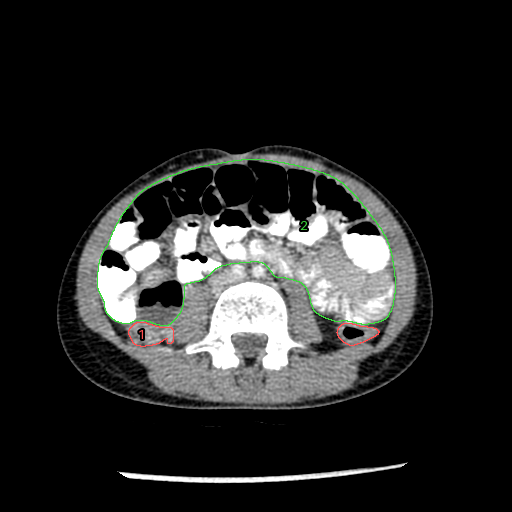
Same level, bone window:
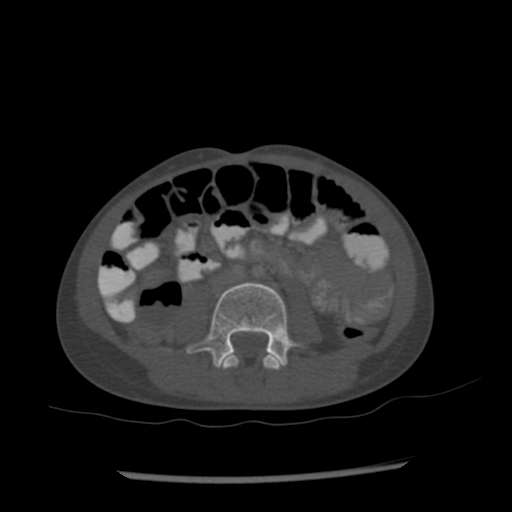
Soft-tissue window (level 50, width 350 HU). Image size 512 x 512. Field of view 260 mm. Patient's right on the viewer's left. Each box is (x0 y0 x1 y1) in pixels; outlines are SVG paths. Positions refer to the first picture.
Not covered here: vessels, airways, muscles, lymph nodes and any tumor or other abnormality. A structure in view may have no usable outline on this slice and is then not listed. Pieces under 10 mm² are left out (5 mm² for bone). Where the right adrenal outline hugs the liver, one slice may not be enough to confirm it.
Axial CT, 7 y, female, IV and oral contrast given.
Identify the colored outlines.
1: large intestine
2: small intestine
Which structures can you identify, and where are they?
[{"structure": "small intestine", "location": ["outline M241 159L272 160L317 170L342 182L358 198L381 228L392 255L395 293L391 311L385 319L361 324L325 318L313 310L308 292L300 282L276 277L257 261L222 265L205 278L187 283L181 311L168 325L145 320L121 323L106 313L97 288L99 259L120 216L136 195L151 184L183 170Z"], "area": "89.1 cm²"},
{"structure": "large intestine", "location": ["outline M136 322H146L160 327H171L173 329V341L171 343H167L166 338L159 343L152 345L140 346L134 344L128 334V330Z", "outline M343 323H352L360 326L373 327L376 328L379 332L375 336L363 342L354 345H349L343 342L338 337L336 332L338 327Z"], "area": "4.0 cm²"},
{"structure": "bones", "location": ["outline M244 282L261 283L278 293L286 310L287 334L292 341L300 344L288 349L287 363L278 369L266 368L263 364L262 359L267 354L265 349L268 336L261 332H236L230 336L234 354L239 361L236 366L224 369L216 367L209 351H186L188 346L201 342L210 332L212 315L220 295L228 288Z"]},
{"structure": "skin surface", "location": ["outline M271 146L308 150L356 174L387 198L410 227L425 258L433 303L429 334L414 361L392 381L374 391L333 405L293 410L165 407L121 397L91 382L73 365L62 346L57 325V303L68 260L93 218L130 184L176 156L209 149L243 155Z"]}]